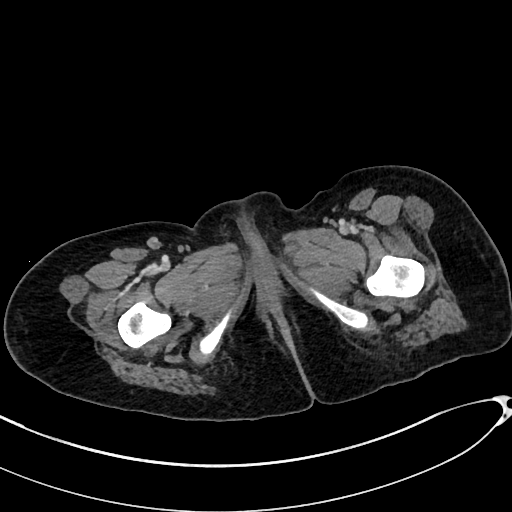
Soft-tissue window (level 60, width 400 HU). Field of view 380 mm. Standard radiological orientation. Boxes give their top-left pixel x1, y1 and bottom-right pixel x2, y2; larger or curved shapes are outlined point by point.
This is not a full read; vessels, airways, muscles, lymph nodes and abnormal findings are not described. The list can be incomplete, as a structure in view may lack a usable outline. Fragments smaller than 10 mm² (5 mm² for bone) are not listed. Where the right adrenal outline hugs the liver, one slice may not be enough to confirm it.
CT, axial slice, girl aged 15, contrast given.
On this slice:
- Right proximal femur: outline [137, 302, 142, 302, 155, 312, 167, 314, 171, 323, 166, 331, 138, 347, 131, 347, 120, 336, 117, 325, 120, 317]
- Left proximal femur: outline [383, 256, 411, 258, 423, 266, 423, 286, 417, 294, 410, 297, 400, 297, 392, 295, 374, 295, 369, 291, 366, 280, 376, 272]
- Other bones: outline [226, 316, 228, 317, 227, 321, 217, 343, 210, 352, 204, 353, 200, 348, 201, 341, 211, 333]; outline [315, 292, 323, 295, 337, 304, 364, 314, 367, 318, 365, 325, 363, 327, 354, 327, 344, 322, 332, 309, 319, 299]
- Outer skin contour: outline [373, 166, 407, 166, 423, 170, 445, 182, 467, 203, 495, 244, 510, 275, 510, 341, 488, 353, 457, 359, 415, 379, 390, 385, 358, 399, 343, 403, 316, 403, 297, 413, 245, 421, 187, 421, 87, 403, 63, 395, 28, 374, 8, 351, 1, 324, 10, 297, 28, 270, 58, 246, 81, 236, 140, 222, 191, 224, 218, 204, 257, 192, 272, 193, 287, 205, 298, 207, 346, 174]